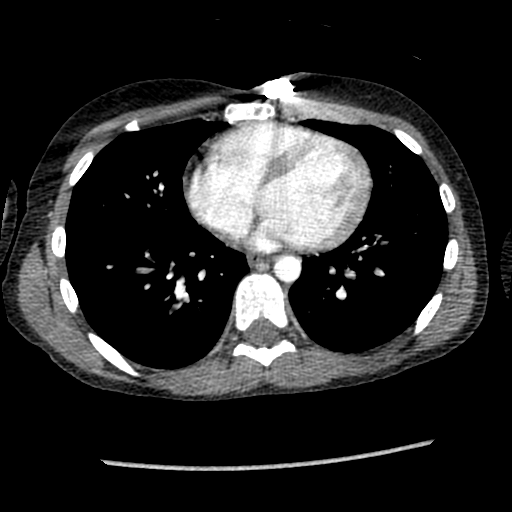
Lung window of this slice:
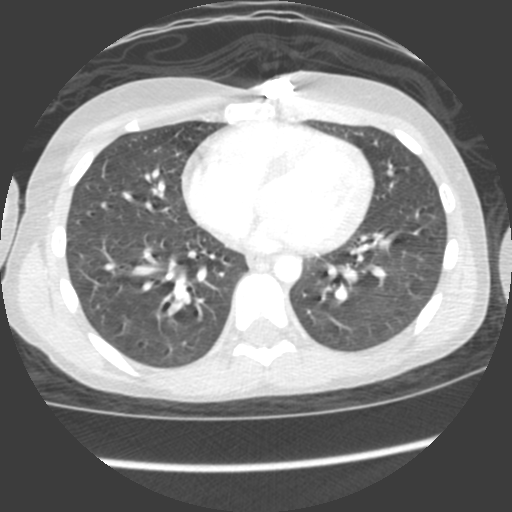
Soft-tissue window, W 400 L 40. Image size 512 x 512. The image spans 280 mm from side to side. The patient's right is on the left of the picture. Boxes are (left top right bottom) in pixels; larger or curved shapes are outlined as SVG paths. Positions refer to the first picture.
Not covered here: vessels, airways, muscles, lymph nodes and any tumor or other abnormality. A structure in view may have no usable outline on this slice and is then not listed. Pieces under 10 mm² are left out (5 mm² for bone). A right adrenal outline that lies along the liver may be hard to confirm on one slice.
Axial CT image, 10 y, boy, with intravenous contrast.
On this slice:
- Spinal canal: (247 320 276 346)
- Right lung: outline M187 120L224 124L203 140L185 163L181 191L187 210L199 226L227 248L242 254L248 268L233 289L227 319L211 348L198 359L179 367H153L123 354L87 320L68 273L66 220L74 187L108 144L127 132Z with a hole M160 181L164 184L162 197L153 192Z with a hole M147 248L158 269L147 275L134 274L133 270L138 265L151 264L143 256Z with a hole M172 259L176 263V274H185L190 302L169 315L167 311L173 301L175 279L165 280L164 276Z with a hole M202 267L206 269V277L199 282L196 274Z
- Left lung: outline M311 120L373 126L394 136L424 163L437 186L445 212L447 241L441 273L431 297L403 330L382 343L359 351H338L315 341L298 320L290 303V289L300 277L304 261L338 248L354 233L364 218L374 187L372 171L362 152L343 139L309 126L307 122Z with a hole M375 233H381L389 242L364 251L359 261L351 250L370 243Z with a hole M329 264L338 269L334 276L327 272Z with a hole M346 265L356 272L355 280L348 281L339 270Z with a hole M375 265L384 271L382 278L372 273Z with a hole M342 284L348 296L341 302L334 292Z
- Heart: outline M256 121L302 126L340 140L363 156L371 175V193L358 224L341 243L314 252L259 253L228 243L193 216L184 194V174L190 160L211 138L234 126Z
- Esophagus: (247 254 265 270)
- Bones: (51 227 65 256); (60 279 77 311); (70 153 92 184); outline M90 334L98 337L113 348L134 373L127 372L119 368L104 357L91 342L89 338Z; (126 120 137 129); (226 103 274 120); outline M283 341L292 344L295 349L294 351H286L281 353L267 365H264L245 354L234 355L233 353L234 349L239 344L251 346L255 349L262 347L271 349Z; (236 274 286 329); (396 130 421 153); outline M438 294L441 296V300L435 313L427 324L420 331L416 332L417 321L421 312L434 296Z; (440 184 455 211); (444 240 458 268)
- Skin surface: outline M297 73L359 78L397 90L426 111L451 142L475 191L490 248L496 251L508 240L511 244L510 281L500 278L494 281L483 317L465 341L436 359L359 385L306 393L184 401L130 395L88 385L60 368L16 330L1 297V281L6 268L5 260L0 267L1 214L25 187L51 139L72 114L110 90L143 80L189 78L248 89Z